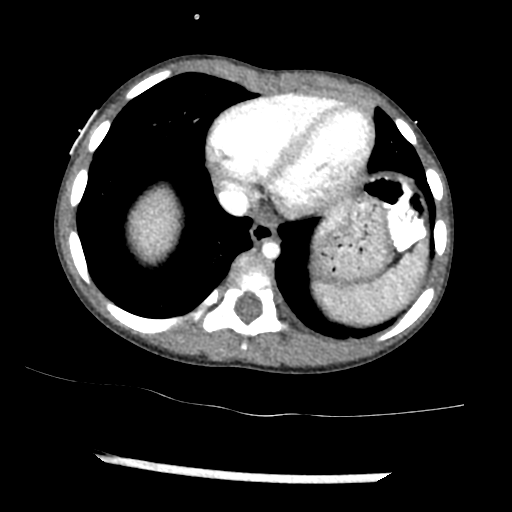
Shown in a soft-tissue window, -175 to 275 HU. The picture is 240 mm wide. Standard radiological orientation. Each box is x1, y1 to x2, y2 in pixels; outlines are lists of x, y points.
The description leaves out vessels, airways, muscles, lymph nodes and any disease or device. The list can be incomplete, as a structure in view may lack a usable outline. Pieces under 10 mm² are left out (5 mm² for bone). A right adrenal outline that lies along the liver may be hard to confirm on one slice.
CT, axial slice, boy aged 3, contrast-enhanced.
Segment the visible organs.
| Structure | Location |
|---|---|
| Right lung | outline [181, 74, 204, 74, 235, 84, 251, 94, 221, 109, 211, 119, 203, 136, 203, 167, 213, 197, 227, 215, 250, 220, 247, 234, 251, 245, 231, 259, 225, 274, 198, 303, 182, 313, 174, 312, 176, 305, 173, 303, 167, 314, 157, 317, 126, 309, 98, 286, 90, 272, 80, 238, 78, 211, 94, 155, 118, 115, 147, 90] with a hole [161, 173, 174, 177, 185, 190, 192, 218, 178, 257, 162, 276, 150, 280, 139, 276, 123, 256, 118, 243, 119, 219, 133, 193, 148, 178] |
| Liver | outline [161, 182, 171, 189, 179, 202, 182, 210, 182, 224, 179, 237, 171, 252, 159, 263, 149, 265, 133, 252, 127, 234, 127, 221, 132, 208, 139, 199, 150, 188]; outline [349, 197, 353, 198, 347, 213, 345, 223, 340, 227, 325, 234, 318, 240, 314, 241, 316, 233, 325, 218, 324, 213, 334, 204] |
| Heart | outline [288, 92, 344, 100, 358, 105, 367, 113, 373, 124, 373, 139, 361, 176, 351, 194, 300, 217, 289, 219, 263, 205, 244, 215, 234, 215, 220, 202, 210, 176, 206, 142, 211, 126, 220, 114, 236, 104] |
| Spinal canal | x1=233 y1=292 x2=262 y2=323 |
| Esophagus | x1=251 y1=221 x2=275 y2=245 |
| Left lung | outline [300, 223, 309, 225, 304, 242, 303, 275, 305, 289, 311, 306, 323, 321, 323, 323, 317, 323, 313, 327, 305, 323, 296, 314, 280, 290, 276, 278, 276, 262, 282, 255, 282, 243, 284, 241, 279, 230, 284, 225]; outline [377, 110, 380, 110, 389, 118, 398, 132, 415, 151, 423, 169, 429, 199, 415, 177, 390, 167, 381, 167, 378, 169, 373, 169, 371, 167, 372, 155, 376, 146] |
| Thymus | outline [303, 89, 327, 89, 353, 94, 369, 101, 373, 106, 374, 111, 372, 115, 360, 104, 349, 99, 333, 95, 305, 91] |
| Stomach | outline [360, 194, 377, 202, 386, 212, 392, 247, 389, 264, 381, 273, 362, 283, 313, 278, 311, 255, 314, 245, 347, 223, 354, 201] |
| Spleen | outline [424, 238, 428, 240, 429, 251, 421, 282, 411, 300, 387, 319, 372, 324, 347, 323, 329, 315, 316, 301, 312, 282, 327, 280, 343, 285, 367, 283, 392, 267] |
| Large intestine | outline [383, 171, 398, 172, 409, 177, 420, 190, 426, 203, 429, 225, 427, 235, 419, 239, 400, 256, 396, 254, 392, 245, 388, 211, 376, 199, 357, 188, 365, 174] |
| Bones | outline [72, 232, 74, 232, 77, 235, 81, 245, 86, 264, 86, 272, 89, 281, 88, 282, 79, 274, 71, 256, 69, 248, 69, 237]; x1=70 y1=169 x2=87 y2=205; x1=88 y1=121 x2=109 y2=151; outline [108, 304, 111, 304, 130, 314, 143, 318, 180, 319, 175, 324, 160, 332, 143, 333, 128, 327, 116, 319, 108, 310]; outline [163, 71, 168, 71, 169, 74, 137, 95, 130, 98, 127, 97, 128, 92, 134, 86, 151, 75]; outline [259, 267, 269, 279, 275, 316, 284, 327, 277, 331, 262, 332, 255, 335, 243, 334, 230, 327, 210, 332, 205, 330, 203, 321, 206, 315, 223, 301, 224, 294, 230, 288, 240, 287, 237, 280, 243, 273, 246, 274, 251, 268] with a hole [247, 289, 253, 291, 259, 297, 263, 309, 262, 314, 248, 325, 236, 315, 233, 309, 237, 297]; x1=204 y1=290 x2=218 y2=305; outline [429, 288, 433, 290, 433, 296, 427, 307, 417, 319, 399, 333, 385, 339, 379, 339, 381, 336, 398, 324, 421, 294]; x1=396 y1=119 x2=416 y2=144; x1=426 y1=169 x2=443 y2=199; x1=434 y1=220 x2=446 y2=255 |
| Skin surface | outline [190, 56, 219, 56, 274, 70, 321, 70, 350, 76, 379, 91, 417, 128, 447, 185, 453, 239, 442, 295, 428, 319, 409, 338, 375, 359, 330, 372, 276, 373, 196, 365, 163, 357, 132, 343, 105, 325, 82, 301, 63, 268, 55, 240, 56, 205, 74, 143, 91, 116, 124, 85, 164, 62] |